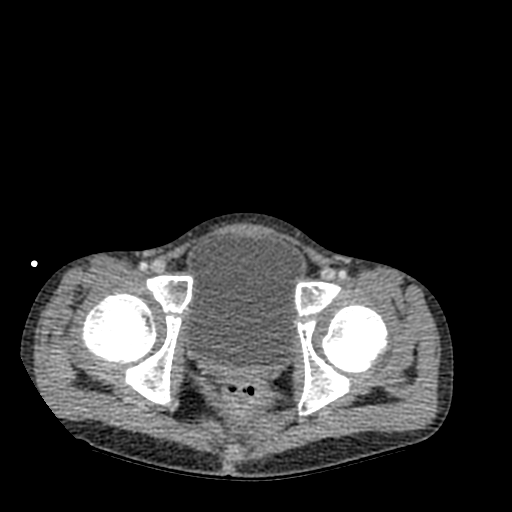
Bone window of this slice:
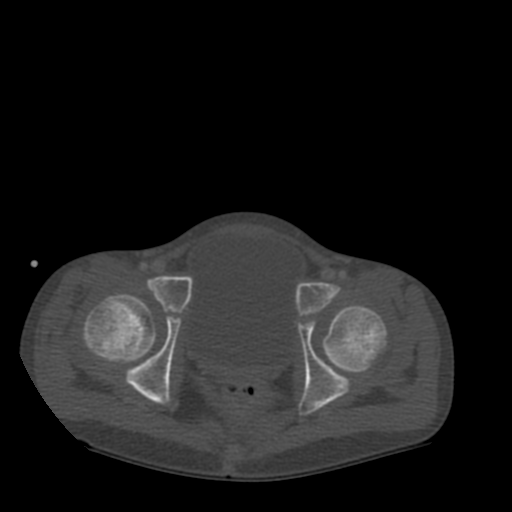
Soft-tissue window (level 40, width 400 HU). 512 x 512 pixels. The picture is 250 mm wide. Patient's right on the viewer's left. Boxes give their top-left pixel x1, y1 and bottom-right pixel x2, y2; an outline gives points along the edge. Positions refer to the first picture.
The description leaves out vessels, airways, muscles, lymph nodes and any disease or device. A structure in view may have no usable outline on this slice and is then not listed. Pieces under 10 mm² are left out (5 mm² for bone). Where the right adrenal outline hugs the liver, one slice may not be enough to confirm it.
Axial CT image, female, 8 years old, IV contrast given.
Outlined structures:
| Organ or tissue | Where |
|---|---|
| Urinary bladder | outline [236, 234, 285, 241, 296, 247, 305, 259, 305, 270, 295, 292, 293, 352, 287, 362, 276, 367, 225, 367, 194, 359, 184, 347, 184, 314, 195, 287, 188, 255, 202, 241] |
| Rectum | x1=207 y1=378 x2=278 y2=427 |
| Right proximal femur | outline [121, 293, 131, 294, 141, 299, 151, 311, 155, 325, 155, 338, 149, 350, 140, 358, 129, 362, 115, 362, 102, 358, 93, 353, 83, 339, 84, 322, 93, 307, 102, 299] |
| Left proximal femur | outline [351, 306, 362, 306, 372, 310, 383, 320, 386, 329, 386, 341, 383, 349, 361, 371, 351, 371, 336, 365, 326, 354, 322, 343, 335, 315, 342, 309] |
| Other bones | outline [169, 315, 175, 318, 178, 317, 181, 321, 171, 361, 169, 378, 170, 399, 162, 404, 153, 402, 143, 396, 126, 383, 125, 378, 127, 369, 138, 365, 162, 347, 167, 335, 166, 317]; x1=146 y1=275 x2=192 y2=313; x1=296 y1=282 x2=340 y2=315; outline [312, 321, 315, 322, 310, 341, 312, 349, 327, 365, 347, 378, 349, 385, 348, 391, 341, 396, 310, 413, 300, 414, 298, 404, 304, 391, 305, 372, 298, 322, 304, 324] |
| Skin surface | outline [241, 212, 265, 214, 283, 220, 326, 248, 395, 268, 417, 280, 431, 293, 445, 317, 453, 354, 451, 401, 444, 420, 434, 433, 407, 449, 336, 469, 285, 479, 243, 481, 181, 475, 124, 461, 94, 449, 64, 425, 34, 383, 21, 348, 26, 319, 47, 280, 66, 264, 84, 256, 158, 246, 211, 218] |